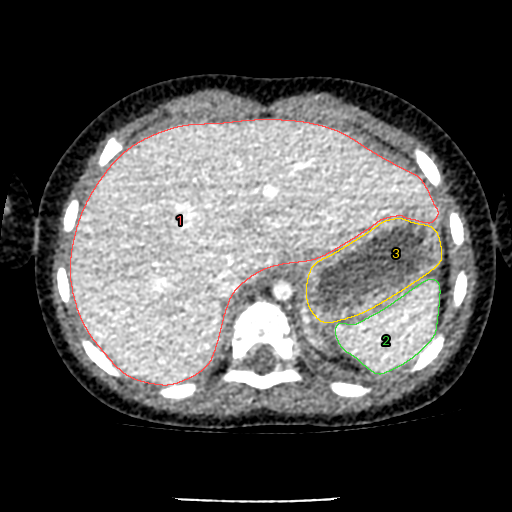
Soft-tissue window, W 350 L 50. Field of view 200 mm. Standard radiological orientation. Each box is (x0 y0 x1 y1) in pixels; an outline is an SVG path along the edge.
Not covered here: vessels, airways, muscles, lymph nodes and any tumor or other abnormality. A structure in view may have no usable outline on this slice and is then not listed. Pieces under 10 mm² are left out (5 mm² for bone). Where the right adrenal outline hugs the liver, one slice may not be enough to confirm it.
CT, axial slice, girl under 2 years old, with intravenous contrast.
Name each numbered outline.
1: liver
2: spleen
3: stomach
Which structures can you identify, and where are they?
[{"structure": "liver", "location": ["outline M254 119L309 122L349 136L417 175L427 188L438 214L429 223L401 215L387 217L325 255L274 265L257 272L243 282L229 299L215 350L201 371L167 385L134 379L117 368L96 344L76 308L70 281V257L76 226L86 201L110 165L144 138L182 125Z"]},
{"structure": "spinal canal", "location": ["outline M262 343L267 344L273 348L277 355V363L273 370L264 374L253 370L248 365V355L250 351L257 345Z"]},
{"structure": "left adrenal gland", "location": ["(300 303 322 335)"]},
{"structure": "stomach", "location": ["outline M394 218L431 226L440 241L439 263L418 280L362 313L333 322L320 321L310 310L306 299L311 267L379 223Z"]},
{"structure": "left kidney", "location": ["(308 334 333 355)"]},
{"structure": "spleen", "location": ["outline M427 279H434L439 284L436 330L431 340L412 358L379 374L368 369L340 346L335 335L338 323L355 324Z"]},
{"structure": "bones", "location": ["(58 270 69 299)", "(64 202 77 229)", "(84 342 116 374)", "(100 139 120 164)", "(162 384 194 398)", "outline M232 370H243L258 375H265L276 370H292L297 374L298 377L293 381H284L268 387H255L245 382L229 381L226 379V375Z", "outline M257 302L272 304L285 316L289 328L287 336L293 342L290 357L284 358L280 356L271 345L263 342L254 344L241 357L234 356L232 341L235 324L240 315Z", "(333 383 365 396)", "(415 338 442 369)", "(416 152 439 183)", "(454 274 466 303)"]},
{"structure": "skin surface", "location": ["outline M213 73L257 77H334L391 92L417 107L447 133L468 160L487 195L510 213L507 218L511 239L510 269L497 281L483 333L469 363L436 400L416 411L360 429L253 427L218 432L182 431L136 419L108 407L90 394L66 367L46 328L31 278L21 270L1 268L0 239L4 212L1 204L18 190L39 187L75 138L116 101L158 82Z"]}]